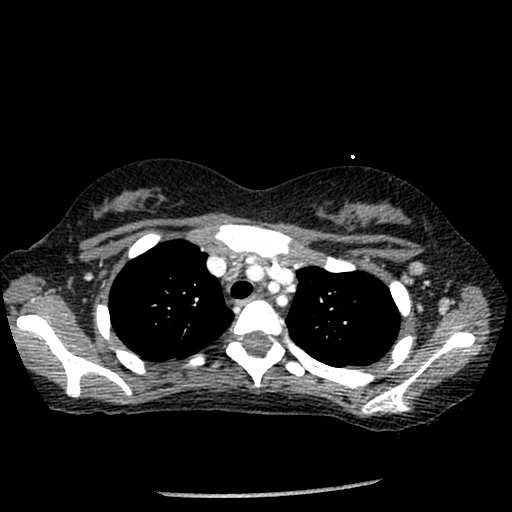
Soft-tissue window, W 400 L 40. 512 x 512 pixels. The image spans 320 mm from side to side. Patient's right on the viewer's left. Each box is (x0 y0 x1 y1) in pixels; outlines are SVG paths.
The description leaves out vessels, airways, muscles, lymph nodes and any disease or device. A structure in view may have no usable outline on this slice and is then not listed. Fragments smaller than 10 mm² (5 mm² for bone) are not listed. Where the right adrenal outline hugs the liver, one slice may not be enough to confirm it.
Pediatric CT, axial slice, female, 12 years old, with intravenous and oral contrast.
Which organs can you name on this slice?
Spinal canal, right lung, left lung, esophagus, right breast and left breast.
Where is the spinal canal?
Outline M255 330H259L264 333L272 343L270 348L266 352L265 356L261 358L252 357L248 355L242 346L243 337L247 333Z.
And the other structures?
- Right lung: outline M175 241L187 242L204 254L205 269L219 284L223 303L233 317L216 338L192 353L184 357L149 359L131 349L116 332L110 316V293L128 263L160 244Z with a hole M196 295L200 299L196 309L190 305Z
- Left lung: outline M313 267L330 274L362 272L387 289L399 323L393 341L381 356L365 364L331 365L313 357L292 338L286 320L300 283L298 272Z
- Esophagus: (237 293 259 306)
- Right breast: outline M140 185H154L168 188L177 194L179 199L178 203L168 210L136 211L112 215L97 220L90 218V212L104 200L126 188Z
- Left breast: outline M340 200H370L391 204L403 211L409 217L411 224L407 226L397 223H384L350 227L318 217L314 214L315 209L320 205Z
- Skeleton: outline M31 314L43 318L70 353L115 373L126 384L131 393L128 395L118 384L104 375L96 372H86L80 376L79 394L76 396L69 394L67 392V375L61 361L43 338L34 332L23 330L17 325L16 322L20 316Z; outline M99 305H104L107 308L109 314V336L107 339L100 333L97 326L96 311Z; outline M117 350H123L136 356L143 363L144 372L138 373L125 366L118 358L116 352Z; outline M148 234H155L159 237V239L154 245L145 251L133 257H130L128 254L130 248L140 238Z; (190 357 203 365); outline M230 224L252 226L279 232L290 238L287 244L288 251L286 253L280 251L271 257L262 256L254 251H234L215 236L221 226Z; outline M232 342H238L249 356L255 358L263 359L274 344V342H277L283 348L284 351L281 358L272 364L262 374L260 378V384L256 386L251 375L240 364L227 354L226 349L228 345Z; outline M257 300H262L271 307L276 314L277 318L282 321V323L280 324L281 330L277 334H268L260 329L252 330L243 334L235 333L234 327L242 310L247 304Z; outline M287 340L313 359L327 366L333 368L356 370L365 374H369L373 377L370 381L363 385L350 387L316 375L305 368L303 370V374L298 376L286 367L289 362L297 363L300 366L302 365L290 350Z; outline M329 257L336 260L347 262L351 264L354 268L343 271H333L326 267V262Z; outline M456 332L470 333L474 337L473 343L467 347L452 348L435 358L407 386L403 392L401 400L407 409L399 410L394 404L390 408L379 409L373 413H365L363 411L364 405L368 402L409 379L424 364L423 363H425L437 351L441 349L446 341Z; outline M407 336H410L412 338V341L406 357L399 365L389 369V367L394 362L392 352L395 346L400 340Z; outline M393 282H399L407 292L410 301V308L409 312L406 315H404L400 311L390 291V285Z
- Outer skin contour: outline M154 158L195 162L256 189L274 186L315 170L344 165L376 168L417 188L482 256L506 296L495 344L472 390L430 423L394 432L371 431L319 415H263L232 411L76 414L51 406L32 379L14 339L1 298V257L43 237L61 220L76 198L104 174L125 164Z